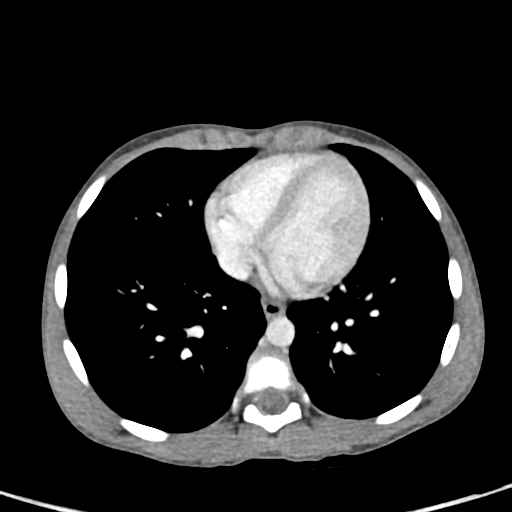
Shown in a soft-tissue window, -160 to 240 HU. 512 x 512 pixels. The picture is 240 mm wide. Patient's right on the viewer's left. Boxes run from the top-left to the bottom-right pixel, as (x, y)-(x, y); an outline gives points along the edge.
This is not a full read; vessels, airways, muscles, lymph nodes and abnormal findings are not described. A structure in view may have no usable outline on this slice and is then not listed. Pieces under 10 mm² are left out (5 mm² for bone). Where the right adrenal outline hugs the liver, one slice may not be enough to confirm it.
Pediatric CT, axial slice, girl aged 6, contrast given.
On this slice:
Spinal canal at (258, 388)-(284, 413). Right lung: outline (160, 148) (214, 151) (251, 148) (254, 151) (210, 191) (203, 204) (202, 217) (209, 250) (221, 271) (250, 286) (259, 295) (265, 328) (247, 357) (243, 377) (229, 406) (210, 423) (190, 431) (167, 431) (115, 411) (91, 383) (68, 333) (64, 311) (68, 296) (68, 251) (78, 223) (117, 173) (133, 160) with a hole (195, 323) (203, 325) (204, 336) (199, 340) (186, 339) (182, 328) with a hole (185, 345) (193, 355) (182, 361) (179, 352); 86.9 cm². Left lung at outline (342, 144) (364, 148) (380, 156) (408, 179) (437, 223) (447, 251) (451, 322) (439, 360) (425, 384) (414, 395) (370, 417) (341, 417) (321, 409) (296, 376) (290, 360) (296, 325) (288, 316) (288, 309) (293, 304) (310, 300) (329, 304) (333, 294) (340, 292) (345, 295) (348, 292) (346, 283) (360, 265) (370, 236) (370, 196) (356, 166) (345, 153) (334, 148) with a hole (347, 317) (356, 321) (351, 328) (343, 325) with a hole (338, 339) (346, 341) (358, 354) (332, 354) (331, 348); 55.3 cm². Heart: outline (292, 149) (327, 150) (346, 159) (356, 170) (365, 189) (369, 219) (361, 250) (345, 275) (321, 295) (290, 300) (270, 295) (227, 273) (210, 245) (204, 214) (206, 202) (213, 191) (245, 163) (260, 154); 42.9 cm². Esophagus at (261, 297)-(285, 320). Bones at (54, 265)-(66, 307); outline (65, 340) (68, 340) (72, 344) (79, 357) (85, 372) (87, 381) (86, 384) (76, 375) (66, 357) (63, 348) (63, 343); (77, 177)-(104, 217); outline (123, 420) (128, 420) (144, 426) (154, 428) (165, 433) (166, 436) (164, 439) (160, 441) (144, 439) (133, 434) (124, 427) (121, 423); (232, 399)-(236, 407); outline (293, 402) (298, 405) (300, 410) (300, 416) (297, 419) (285, 423) (272, 432) (268, 431) (258, 424) (249, 422) (244, 418) (245, 409) (249, 405) (253, 405) (262, 415) (276, 415) (284, 412) (288, 406); (245, 356)-(289, 391); (305, 396)-(309, 404); outline (416, 396) (419, 396) (420, 400) (407, 414) (390, 423) (384, 424) (377, 422) (379, 416); (416, 181)-(440, 219); (441, 324)-(459, 365); (448, 260)-(462, 297). Skin surface: outline (301, 120) (338, 124) (382, 140) (409, 159) (446, 202) (469, 250) (483, 310) (483, 356) (467, 395) (443, 417) (383, 447) (317, 461) (260, 460) (216, 469) (192, 470) (108, 447) (88, 438) (60, 408) (48, 380) (42, 350) (42, 302) (48, 263) (59, 229) (76, 197) (112, 154) (146, 134) (187, 124) (260, 128).